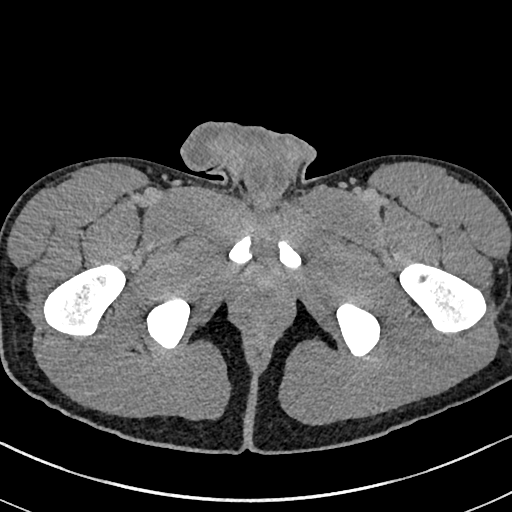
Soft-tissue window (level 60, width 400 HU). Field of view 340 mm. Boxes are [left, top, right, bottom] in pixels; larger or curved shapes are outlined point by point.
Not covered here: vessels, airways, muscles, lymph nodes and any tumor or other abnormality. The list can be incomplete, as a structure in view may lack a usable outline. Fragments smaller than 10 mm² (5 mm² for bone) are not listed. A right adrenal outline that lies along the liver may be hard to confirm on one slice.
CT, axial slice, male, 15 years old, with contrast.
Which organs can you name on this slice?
Prostate, right proximal femur and left proximal femur.
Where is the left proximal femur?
Outline 413,264 436,268 474,287 484,301 484,310 480,318 464,329 456,331 437,329 430,317 400,282 402,271.
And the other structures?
Prostate: [256, 272, 273, 289]
Right proximal femur: outline 106,265 119,269 125,280 120,292 102,313 94,331 88,335 77,335 52,327 44,314 45,304 50,294 78,274
Other bones: [147, 298, 189, 348]; [229, 236, 251, 263]; [278, 241, 300, 268]; [336, 303, 380, 356]
Skin surface: outline 207,122 233,122 295,136 311,147 311,170 315,174 328,174 379,156 411,154 461,166 491,185 511,208 511,380 471,401 376,439 335,449 286,455 214,455 142,445 67,417 23,391 1,369 0,363 1,221 32,184 55,170 78,162 124,156 164,166 178,166 187,137